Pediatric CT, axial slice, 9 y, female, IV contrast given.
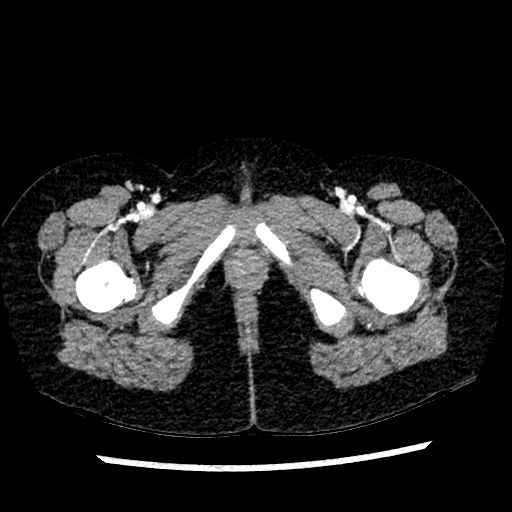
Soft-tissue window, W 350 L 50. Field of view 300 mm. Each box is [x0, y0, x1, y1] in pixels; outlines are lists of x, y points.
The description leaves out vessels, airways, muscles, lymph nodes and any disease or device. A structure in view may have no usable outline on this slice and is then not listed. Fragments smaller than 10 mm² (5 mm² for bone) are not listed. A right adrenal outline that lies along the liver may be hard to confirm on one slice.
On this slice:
The right proximal femur is at [76, 262, 135, 311]; 7.4 cm². The left proximal femur is at [359, 260, 418, 313]; 7.9 cm². Other bones at outline 228,226 231,226 234,229 233,237 218,256 192,283 175,318 169,323 163,323 156,319 152,312 152,307 165,297 182,288 188,282 208,246; outline 261,223 264,224 285,246 289,258 289,263 285,262 278,257 258,237 256,234 256,227; [310, 289, 345, 325]. The skin surface is at outline 247,137 292,142 328,162 371,154 416,160 447,172 469,189 495,223 503,246 503,276 497,315 481,364 470,381 403,413 353,429 316,435 273,435 250,430 220,437 180,437 123,427 92,413 60,405 38,388 18,349 1,298 1,221 22,194 50,170 79,158 126,153 168,168 210,142.